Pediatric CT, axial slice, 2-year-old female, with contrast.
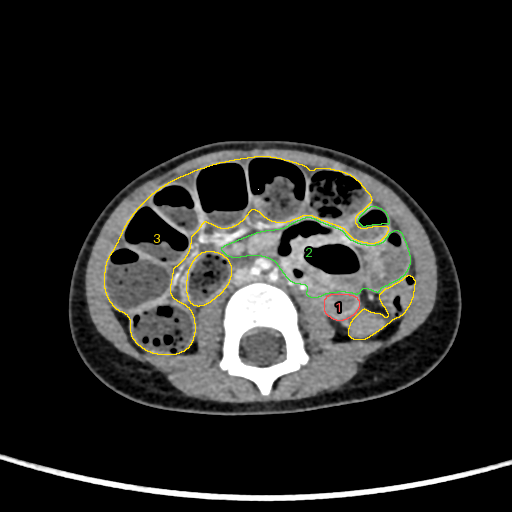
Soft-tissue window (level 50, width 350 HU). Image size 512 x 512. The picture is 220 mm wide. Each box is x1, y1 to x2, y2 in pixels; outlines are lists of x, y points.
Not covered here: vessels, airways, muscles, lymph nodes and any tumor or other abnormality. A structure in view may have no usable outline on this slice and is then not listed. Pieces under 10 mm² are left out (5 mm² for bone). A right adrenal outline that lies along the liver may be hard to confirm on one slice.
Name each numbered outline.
1: duodenum
2: small intestine
3: large intestine
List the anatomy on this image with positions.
- Duodenum: x1=324 y1=294 x2=359 y2=320
- Small intestine: outline [305, 217, 338, 228, 351, 240, 367, 245, 378, 244, 390, 232, 400, 231, 410, 255, 407, 271, 378, 292, 363, 288, 357, 294, 338, 291, 310, 297, 306, 294, 307, 287, 290, 281, 273, 260, 260, 255, 231, 257, 221, 250, 224, 245, 248, 235, 283, 228]; x1=358 y1=206 x2=389 y2=226
- Large intestine: outline [254, 156, 281, 158, 310, 170, 330, 168, 350, 174, 372, 199, 356, 216, 355, 222, 361, 228, 387, 226, 386, 235, 378, 242, 367, 243, 353, 239, 343, 228, 311, 215, 275, 222, 254, 209, 238, 224, 228, 228, 205, 221, 191, 237, 187, 255, 173, 269, 170, 285, 172, 296, 189, 307, 193, 314, 193, 340, 188, 348, 176, 354, 145, 350, 132, 338, 129, 318, 112, 305, 104, 288, 106, 261, 124, 226, 136, 209, 168, 182, 212, 164]; x1=186 y1=251 x2=231 y2=306; outline [407, 275, 413, 277, 415, 284, 413, 297, 405, 312, 365, 339, 351, 338, 348, 335, 350, 322, 362, 309, 364, 308, 371, 312, 380, 313, 385, 317, 388, 315, 379, 299, 379, 294, 385, 288, 398, 282]
- Bones: outline [255, 283, 273, 286, 287, 296, 295, 310, 297, 330, 308, 358, 298, 369, 278, 376, 271, 383, 267, 394, 263, 394, 254, 381, 232, 375, 220, 366, 224, 357, 224, 320, 228, 303, 238, 290] with a hole [253, 327, 271, 327, 282, 333, 286, 341, 286, 356, 281, 362, 258, 367, 245, 364, 240, 359, 239, 339]
- Skin surface: outline [237, 141, 304, 143, 345, 154, 387, 175, 427, 214, 453, 260, 461, 305, 455, 337, 443, 358, 426, 375, 401, 390, 356, 403, 273, 415, 214, 415, 171, 411, 138, 403, 112, 390, 88, 368, 70, 330, 69, 291, 78, 254, 94, 222, 124, 187, 155, 166, 196, 148]